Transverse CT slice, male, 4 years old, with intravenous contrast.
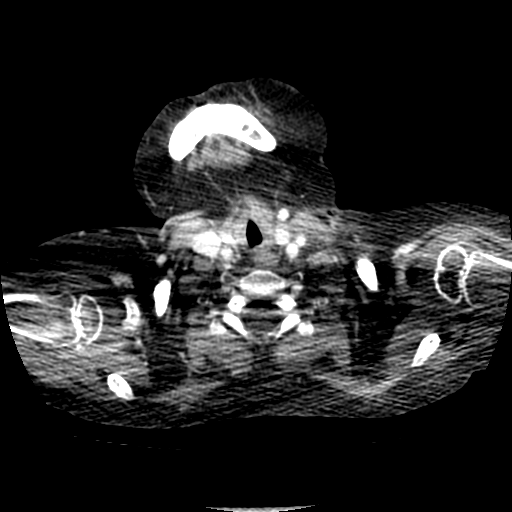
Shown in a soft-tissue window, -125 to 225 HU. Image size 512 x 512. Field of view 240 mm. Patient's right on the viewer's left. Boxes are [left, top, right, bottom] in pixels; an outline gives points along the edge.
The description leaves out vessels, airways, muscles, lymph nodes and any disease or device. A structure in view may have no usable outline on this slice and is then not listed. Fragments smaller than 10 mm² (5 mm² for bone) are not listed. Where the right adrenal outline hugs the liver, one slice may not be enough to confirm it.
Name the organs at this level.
Spinal canal and esophagus.
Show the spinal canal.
Outline 256,302 264,302 271,304 278,310 279,320 273,328 268,330 252,329 247,326 243,321 242,314 245,308 248,305.
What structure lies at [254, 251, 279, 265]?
Esophagus.
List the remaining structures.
Bones: outline 39,293 52,296 67,294 71,297 87,295 94,298 101,313 101,329 97,336 89,341 81,336 76,342 75,334 43,340 15,332 14,327 34,334 42,334 50,330 49,311 46,307 32,299 15,299 11,301 4,299 5,296 12,294 34,295; [108, 374, 132, 399]; [126, 303, 138, 328]; [154, 281, 169, 314]; outline 207,104 232,104 243,108 273,138 275,142 273,147 264,151 230,135 215,133 204,135 186,155 181,159 176,159 170,154 168,147 172,132 193,110; [210, 322, 224, 333]; outline 259,268 269,269 275,274 284,294 293,304 288,312 296,314 300,322 308,322 312,327 310,333 300,332 297,323 283,330 281,324 289,313 277,303 272,303 266,299 252,299 244,304 239,311 232,313 240,321 245,333 241,333 225,321 224,314 231,311 228,305 239,292 241,279 251,270; [357, 259, 376, 289]; outline 429,334 436,334 439,339 439,342 436,348 421,363 415,365 413,364 414,357 420,343; outline 454,244 463,248 468,255 475,252 474,258 481,262 475,263 469,268 465,284 468,292 467,296 463,300 458,297 451,302 446,302 439,296 439,289 434,276 440,253 446,247; outline 479,252 483,254 490,254 496,258 506,260 510,262 510,267 492,261 485,256 481,255
Skin surface: outline 251,77 282,81 301,92 319,111 326,128 329,169 338,195 346,204 361,209 386,209 429,201 458,201 484,206 510,218 510,302 489,357 470,379 451,394 418,409 383,418 260,417 176,429 138,429 95,423 55,407 32,379 1,303 1,248 24,249 77,230 140,222 146,211 134,182 133,164 140,140 153,119 179,98 222,82